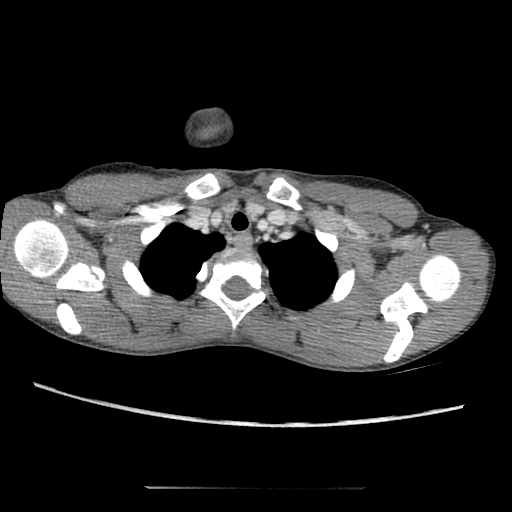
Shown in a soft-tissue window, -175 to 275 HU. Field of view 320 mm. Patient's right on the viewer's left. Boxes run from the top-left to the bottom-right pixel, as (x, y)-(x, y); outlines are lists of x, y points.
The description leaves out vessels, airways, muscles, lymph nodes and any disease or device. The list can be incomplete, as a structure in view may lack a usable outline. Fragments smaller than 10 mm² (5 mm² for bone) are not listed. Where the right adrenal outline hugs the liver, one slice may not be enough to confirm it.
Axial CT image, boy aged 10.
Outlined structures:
[{"structure": "right lung", "location": ["outline (171, 224) (180, 224) (204, 236) (218, 234) (223, 239) (223, 246) (201, 263) (199, 270) (193, 276) (195, 284) (191, 292) (184, 297) (176, 297) (171, 293) (155, 289) (146, 281) (140, 270) (142, 257) (148, 247)"]},
{"structure": "spinal canal", "location": ["outline (235, 276) (243, 278) (250, 286) (245, 296) (238, 300) (229, 297) (225, 292) (223, 286) (223, 284) (227, 280)"]},
{"structure": "esophagus", "location": ["outline (237, 232) (248, 232) (251, 234) (253, 241) (250, 247) (237, 246) (233, 243) (233, 236)"]},
{"structure": "left lung", "location": ["outline (300, 234) (312, 236) (331, 255) (335, 267) (335, 282) (321, 301) (304, 309) (294, 309) (285, 305) (274, 292) (270, 282) (270, 269) (264, 262) (259, 248) (266, 242) (277, 244)"]},
{"structure": "skeleton", "location": ["outline (37, 220) (44, 220) (56, 226) (64, 237) (68, 249) (67, 255) (60, 266) (50, 275) (42, 277) (33, 275) (26, 269) (17, 259) (14, 250) (14, 243) (19, 231) (26, 224)", "outline (79, 262) (85, 264) (88, 267) (98, 267) (103, 271) (104, 277) (101, 282) (103, 287) (101, 289) (96, 291) (84, 291) (78, 289) (58, 288) (56, 286) (58, 280) (74, 264)", "outline (62, 303) (67, 304) (71, 308) (81, 328) (81, 330) (78, 333) (70, 333) (66, 331) (60, 323) (57, 317) (56, 310) (58, 306)", "outline (126, 261) (132, 263) (136, 267) (142, 280) (149, 290) (148, 295) (142, 295) (138, 293) (124, 277) (122, 268)", "outline (164, 222) (165, 223) (163, 227) (154, 238) (145, 244) (142, 242) (140, 236) (145, 228)", "outline (209, 173) (212, 174) (217, 180) (219, 189) (215, 193) (204, 198) (196, 200) (190, 197) (185, 190) (186, 187) (193, 181)", "(197, 263)-(207, 280)", "outline (240, 260) (251, 260) (259, 265) (261, 268) (260, 287) (258, 289) (252, 287) (243, 277) (235, 274) (220, 286) (221, 291) (234, 301) (243, 300) (253, 293) (260, 291) (265, 294) (265, 297) (260, 303) (248, 311) (235, 327) (233, 327) (229, 316) (215, 302) (202, 295) (201, 292) (209, 283) (213, 275) (215, 264) (226, 264)", "outline (278, 177) (283, 178) (297, 190) (299, 195) (296, 199) (296, 202) (300, 206) (300, 209) (296, 210) (289, 205) (274, 201) (267, 196) (270, 186) (273, 181)", "outline (316, 230) (320, 232) (334, 234) (337, 240) (337, 247) (333, 251) (323, 244) (318, 239) (316, 235)", "outline (348, 270) (353, 270) (354, 272) (354, 279) (351, 289) (343, 299) (335, 301) (333, 299) (333, 293) (336, 283) (339, 278)", "outline (405, 282) (411, 285) (418, 297) (426, 305) (427, 310) (425, 312) (415, 311) (406, 318) (412, 328) (412, 337) (397, 359) (386, 361) (384, 356) (395, 334) (399, 331) (399, 327) (392, 321) (386, 321) (380, 310) (380, 306) (388, 296) (396, 292)", "outline (439, 255) (450, 259) (456, 265) (459, 272) (459, 281) (454, 292) (448, 298) (441, 301) (432, 299) (427, 295) (420, 284) (420, 272) (422, 268) (429, 260)"]},
{"structure": "outer skin contour", "location": ["outline (112, 162) (181, 169) (279, 168) (382, 180) (406, 192) (429, 212) (472, 229) (489, 244) (495, 260) (489, 297) (477, 319) (458, 337) (418, 361) (383, 371) (328, 371) (257, 349) (232, 345) (160, 355) (126, 355) (67, 341) (32, 322) (1, 294) (1, 214) (18, 196) (56, 188) (88, 168)", "outline (206, 108) (216, 108) (221, 110) (227, 115) (231, 123) (231, 133) (229, 137) (223, 143) (207, 148) (194, 145) (190, 142) (186, 135) (186, 124) (189, 118) (197, 111)"]}]